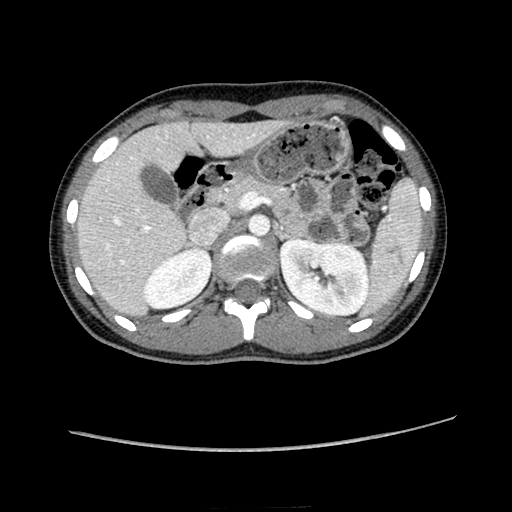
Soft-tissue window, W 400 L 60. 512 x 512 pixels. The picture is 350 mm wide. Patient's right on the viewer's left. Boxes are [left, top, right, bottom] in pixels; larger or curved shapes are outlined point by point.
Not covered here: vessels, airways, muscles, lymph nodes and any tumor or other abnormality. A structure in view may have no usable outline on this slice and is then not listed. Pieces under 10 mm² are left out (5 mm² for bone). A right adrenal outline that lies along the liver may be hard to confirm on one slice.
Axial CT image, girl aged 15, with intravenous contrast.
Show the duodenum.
Outline 215,162 228,162 229,170 234,174 237,174 239,177 235,181 215,190 209,196 205,204 191,216 187,223 182,224 175,213 176,208 192,189 196,178 202,169.
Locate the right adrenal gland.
At [184, 242, 198, 248].
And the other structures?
- Spinal canal: [235, 278, 260, 302]
- Liver: outline 272,120 292,122 240,153 215,156 201,143 202,156 187,152 172,170 154,161 140,165 137,180 142,192 172,212 185,231 185,241 158,263 145,279 142,287 142,296 148,307 145,313 133,315 111,306 87,274 77,239 82,197 104,161 135,134 162,124 178,121 237,124
- Gallbladder: [139, 162, 177, 205]
- Spleen: outline 407,177 415,186 420,213 420,232 415,255 394,293 373,312 359,316 370,291 370,268 376,231 388,214 392,190
- Stomach: outline 309,121 333,122 345,131 348,153 343,164 334,171 326,174 303,172 286,183 270,183 250,173 241,174 230,168 235,160 278,131
- Pancreas: outline 246,176 250,176 260,182 269,185 284,186 287,188 288,192 282,196 272,196 266,195 255,189 249,190 239,198 238,203 241,209 238,211 229,210 221,203 210,201 210,197 215,192 237,182
- Small intestine: outline 346,170 354,175 355,199 370,228 369,239 361,245 351,245 342,242 320,242 287,232 272,210 274,201 290,195 304,178 327,182
- Large intestine: outline 186,155 195,156 204,160 205,162 197,172 191,187 185,192 180,192 174,180 173,173; outline 358,117 369,122 378,131 395,150 403,164 403,170 385,200 376,209 369,209 362,205 356,194 357,171 347,125 351,119
- Left adrenal gland: [279, 231, 299, 241]
- Right kidney: outline 192,249 204,250 210,259 209,276 203,288 193,298 179,305 167,308 151,307 144,297 144,286 149,276 167,259
- Left kidney: outline 291,240 345,244 361,254 367,272 368,290 356,311 346,315 324,313 295,297 286,284 280,261 282,245
- Bones: [66, 199, 78, 223]; outline 77,267 79,267 86,275 93,293 88,293 77,280 75,275 75,269; outline 112,137 115,137 118,141 115,149 105,159 95,162 93,160 93,156 96,150 106,140; [114, 315, 136, 331]; outline 182,309 188,309 190,311 181,319 175,322 163,321 162,318 165,315; outline 241,235 253,236 258,240 259,245 258,246 249,244 243,249 234,253 229,251 224,254 222,252 222,249 226,243 232,238; outline 228,299 231,299 238,304 242,305 246,309 249,309 259,301 264,301 266,299 269,300 267,310 263,313 258,314 255,319 253,336 250,339 246,339 243,335 243,326 241,320 236,315 229,314 224,309 225,302; [242, 274, 263, 280]; outline 290,301 293,301 309,310 313,315 310,318 300,317 296,314 288,303; [349, 318, 372, 332]; outline 385,126 392,129 401,138 404,143 404,149 401,150 395,148 386,139 383,134 383,129; outline 420,252 423,252 424,255 422,266 418,274 410,281 409,273 411,267 417,255; [419, 187, 431, 210]
- Skin surface: outline 281,80 335,82 365,92 407,128 429,158 445,202 447,243 439,277 418,318 388,345 315,365 267,361 180,365 139,357 92,336 62,296 52,271 48,247 56,193 75,154 114,117 156,92 206,82